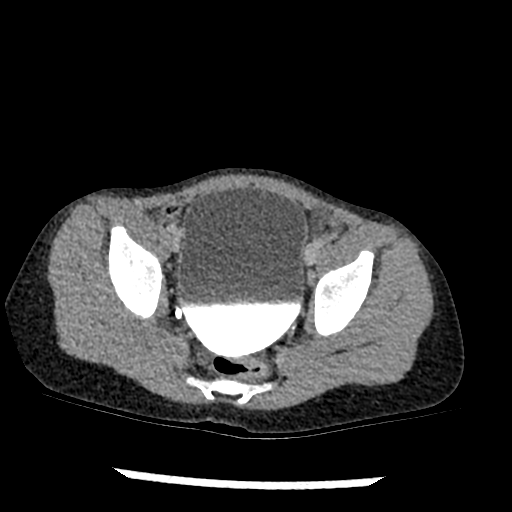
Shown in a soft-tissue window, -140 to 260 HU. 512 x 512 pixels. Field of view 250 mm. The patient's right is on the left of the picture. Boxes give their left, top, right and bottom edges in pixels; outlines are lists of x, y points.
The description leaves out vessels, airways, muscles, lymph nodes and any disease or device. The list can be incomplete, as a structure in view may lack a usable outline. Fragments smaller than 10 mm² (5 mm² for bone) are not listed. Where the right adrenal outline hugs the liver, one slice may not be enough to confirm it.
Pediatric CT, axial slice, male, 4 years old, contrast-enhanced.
Anatomy:
- Small bowel: left=157, top=200, right=183, bottom=220
- Large bowel: left=328, top=216, right=339, bottom=227
- Bladder: outline (233, 186) (266, 188) (293, 199) (305, 215) (307, 238) (301, 251) (303, 300) (292, 323) (275, 341) (258, 351) (225, 356) (206, 348) (190, 329) (178, 298) (177, 266) (184, 217) (190, 204) (204, 192)
- Rectum: left=211, top=356, right=270, bottom=382
- Bone: outline (116, 226) (122, 226) (128, 236) (153, 255) (159, 263) (162, 275) (160, 292) (156, 308) (149, 317) (137, 315) (126, 307) (111, 280) (108, 257) (111, 230); outline (188, 378) (193, 378) (195, 380) (207, 383) (219, 380) (229, 380) (249, 386) (263, 386) (265, 384) (270, 384) (271, 387) (264, 391) (255, 393) (246, 402) (239, 403) (238, 400) (243, 395) (241, 393) (231, 394) (217, 390) (212, 390) (211, 394) (213, 398) (208, 399) (197, 386) (192, 385) (187, 381); outline (363, 250) (373, 254) (370, 283) (365, 297) (354, 316) (343, 328) (334, 333) (322, 335) (317, 331) (314, 322) (316, 286) (325, 274) (351, 263)
- Body surface (skin): outline (224, 168) (256, 168) (292, 176) (338, 198) (390, 216) (422, 243) (447, 282) (462, 337) (462, 372) (445, 399) (425, 409) (322, 429) (255, 433) (209, 423) (155, 419) (103, 407) (58, 393) (34, 376) (16, 343) (6, 301) (28, 252) (49, 220) (71, 202) (92, 192) (166, 185)